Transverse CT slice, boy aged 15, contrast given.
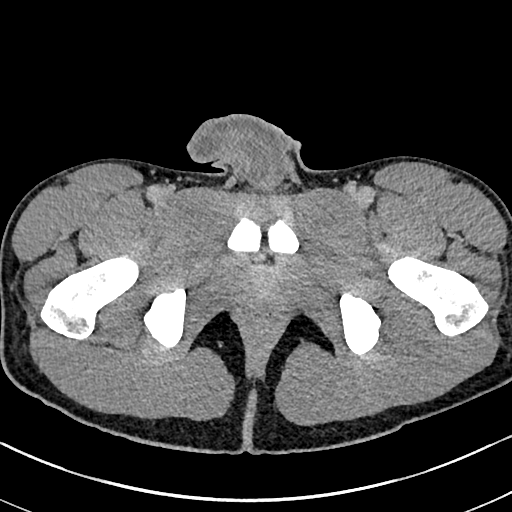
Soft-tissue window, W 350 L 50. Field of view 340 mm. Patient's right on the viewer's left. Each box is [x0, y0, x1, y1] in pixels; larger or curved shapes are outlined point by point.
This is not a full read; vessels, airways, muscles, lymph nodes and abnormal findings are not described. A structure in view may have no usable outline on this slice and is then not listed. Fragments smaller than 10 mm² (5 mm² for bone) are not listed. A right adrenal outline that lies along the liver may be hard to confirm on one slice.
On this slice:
Upper right femur: outline 115,258 126,258 134,262 138,267 137,277 128,289 96,311 93,329 87,336 69,337 45,323 41,311 53,288 73,274
Rectum: [252, 307, 274, 326]
Prostate gland: [252, 264, 275, 288]
Upper left femur: outline 403,258 413,258 455,272 468,280 487,305 483,317 460,333 442,332 436,325 433,312 401,290 390,279 389,267
Remaining bones: [144, 288, 185, 348]; [227, 217, 261, 251]; [268, 220, 298, 253]; [339, 293, 380, 354]
Body surface (skin): outline 231,114 248,114 275,125 295,140 304,161 318,170 337,170 394,156 415,156 459,168 486,184 510,208 511,213 511,382 371,441 287,455 249,455 246,452 243,455 217,455 143,445 79,423 21,391 1,371 0,365 0,240 1,232 19,202 46,178 93,160 124,158 176,170 189,168 193,164 189,143 195,131 208,120